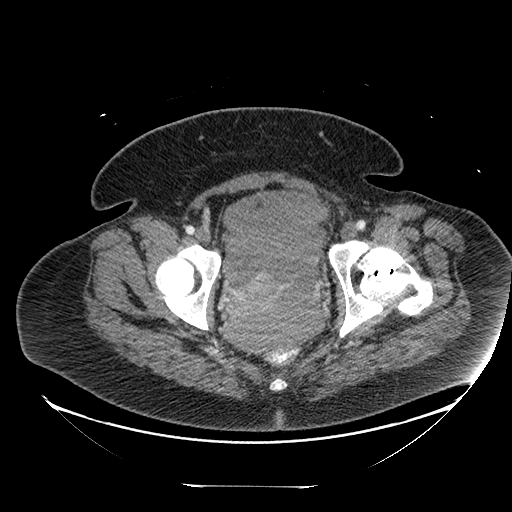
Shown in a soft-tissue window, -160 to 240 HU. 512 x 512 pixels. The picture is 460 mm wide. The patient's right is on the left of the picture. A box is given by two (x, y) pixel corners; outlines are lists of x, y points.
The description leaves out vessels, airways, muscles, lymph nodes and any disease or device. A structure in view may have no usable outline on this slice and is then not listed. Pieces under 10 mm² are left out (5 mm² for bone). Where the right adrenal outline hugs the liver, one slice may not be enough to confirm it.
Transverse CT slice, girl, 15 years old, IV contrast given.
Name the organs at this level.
Rectum, uterus and cervix, right femoral head and left femoral head.
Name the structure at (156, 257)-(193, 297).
Right femoral head.
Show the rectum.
At (262, 344)-(301, 367).
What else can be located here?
Uterus and cervix: (241, 269)-(287, 307)
Left femoral head: outline (378, 247) (387, 247) (397, 252) (429, 283) (433, 296) (427, 306) (413, 315) (409, 315) (397, 307) (402, 299) (418, 293) (411, 284) (391, 297) (381, 300) (372, 300) (363, 295) (360, 289) (360, 281) (365, 273) (356, 264) (368, 251)
Other bones: outline (195, 244) (205, 250) (215, 252) (220, 257) (220, 267) (210, 289) (206, 305) (206, 322) (208, 325) (206, 329) (197, 327) (179, 317) (170, 309) (164, 299) (166, 295) (173, 298) (181, 297) (192, 289) (194, 285) (193, 267) (177, 255) (181, 250); outline (353, 240) (363, 242) (370, 248) (355, 264) (364, 273) (359, 281) (360, 292) (367, 299) (372, 301) (382, 300) (384, 304) (379, 313) (360, 323) (342, 336) (340, 330) (345, 318) (346, 304) (340, 280) (330, 261) (329, 252) (334, 245) (344, 244)
Skin surface: outline (242, 106) (318, 110) (374, 130) (394, 146) (402, 160) (402, 168) (397, 174) (375, 179) (378, 185) (389, 190) (417, 192) (470, 210) (482, 218) (511, 251) (511, 287) (500, 332) (489, 361) (470, 386) (433, 395) (339, 429) (271, 437) (285, 434) (227, 433) (229, 436) (173, 427) (123, 411) (39, 367) (25, 356) (17, 334) (15, 307) (26, 275) (51, 249) (114, 217) (121, 210) (118, 207) (99, 210) (91, 202) (93, 182) (106, 162) (126, 144) (154, 128) (201, 112); (252, 436)-(266, 437)